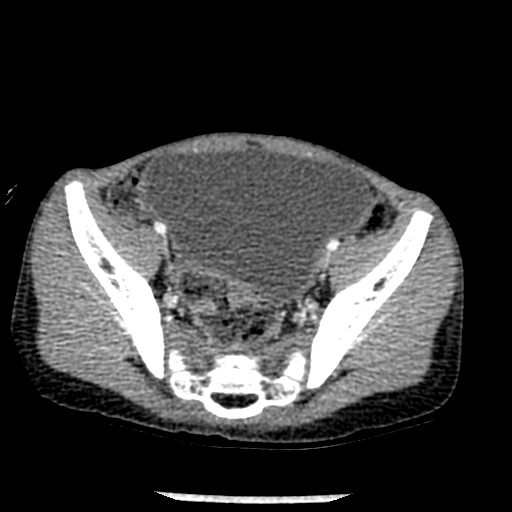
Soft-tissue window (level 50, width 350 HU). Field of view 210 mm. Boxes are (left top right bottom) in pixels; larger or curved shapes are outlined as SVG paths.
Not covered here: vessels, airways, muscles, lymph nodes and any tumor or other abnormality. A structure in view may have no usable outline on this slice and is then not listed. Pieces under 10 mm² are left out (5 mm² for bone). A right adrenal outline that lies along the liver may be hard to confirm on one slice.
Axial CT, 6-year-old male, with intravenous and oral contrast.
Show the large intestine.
At (106 166 145 221); outline M176 266L216 274L268 302L280 303L283 314L277 329L263 342L241 351H226L216 346L201 334L175 295L172 273Z; outline M377 195L383 199L387 206L389 214V223L385 229L377 233L363 232L360 229L367 221L374 199Z.
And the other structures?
- Urinary bladder: outline M239 147L266 148L333 160L360 173L369 186L371 203L362 223L325 244L312 283L292 301L270 299L220 273L184 265L178 259L165 228L142 204V174L159 154Z
- Skeleton: outline M75 181L82 185L87 206L103 236L116 253L147 282L152 292L163 338V376L160 378L146 365L132 335L122 324L124 319L89 268L74 239L65 187Z; outline M173 351L181 357L180 361L184 366L182 370L193 375H206L220 365L217 360L231 355L254 360V370L263 376L276 379L285 374L294 354L299 353L305 362L303 374L296 380L300 388L290 402L267 405L252 416L228 418L212 413L198 399H185L176 394L170 381L173 371L169 360Z with a hole M213 391L255 393L258 399L245 408L229 409L209 397Z; outline M416 211L429 214L431 219L410 270L355 336L330 374L318 386L309 388L312 343L326 308L339 292L365 277L383 260L399 241Z
- Outer skin contour: outline M223 131L288 135L323 144L425 194L439 206L457 239L464 275L459 374L451 394L440 407L404 423L330 441L253 444L169 433L75 411L55 403L38 388L18 349L11 314L26 235L46 191L60 176L75 168L110 164L174 140Z